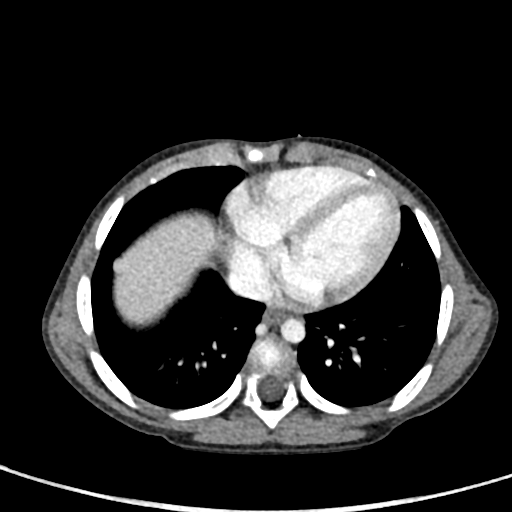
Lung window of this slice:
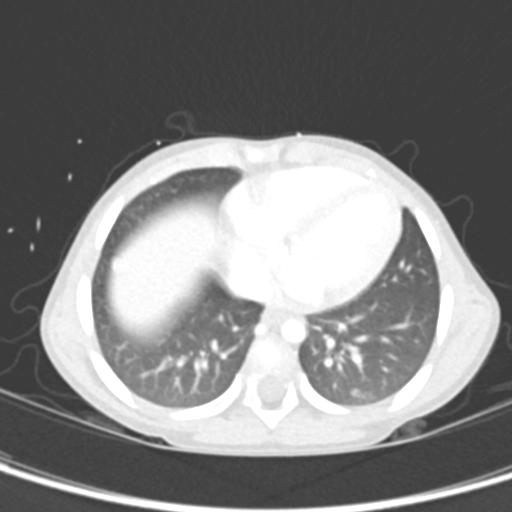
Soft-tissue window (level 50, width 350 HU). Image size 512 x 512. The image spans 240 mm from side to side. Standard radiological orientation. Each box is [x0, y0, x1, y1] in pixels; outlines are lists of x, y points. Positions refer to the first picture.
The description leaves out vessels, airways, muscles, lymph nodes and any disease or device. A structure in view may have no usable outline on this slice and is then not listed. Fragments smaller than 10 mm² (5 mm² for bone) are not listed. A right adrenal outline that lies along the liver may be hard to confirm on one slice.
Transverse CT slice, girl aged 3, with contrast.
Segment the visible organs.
- Right lung: outline 206,166 232,166 242,172 242,177 215,209 192,206 173,211 153,222 114,258 111,263 114,311 130,330 150,330 166,318 191,292 201,274 207,271 215,272 234,295 259,302 264,309 245,360 226,390 200,405 164,407 133,393 102,355 92,314 92,275 114,222 134,196 175,172; 43.7 cm²
- Liver: outline 190,207 207,209 216,216 220,230 219,250 199,269 190,290 161,323 135,331 122,321 113,303 113,280 126,268 125,251 152,224; 18.5 cm²
- Heart: outline 316,165 355,172 377,182 392,194 398,207 399,229 387,257 355,294 319,309 299,312 282,304 238,295 226,283 219,260 223,244 220,211 224,200 249,178; 46.3 cm²
- Spinal canal: [258, 376, 285, 402]
- Esophagus: [263, 309, 286, 325]
- Left lung: outline 405,207 421,229 439,277 439,310 431,347 414,375 391,395 362,405 335,403 311,385 298,360 298,348 308,332 306,317 351,300 370,284 398,241 with a hole 349,345 355,346 362,356 360,366 351,359; 33.5 cm²
- Bones: [76, 278, 91, 332]; outline 93,353 99,355 103,359 115,376 125,387 131,398 131,405 119,398 102,380 94,366 91,356; outline 118,199 122,200 121,207 105,238 101,244 97,245 96,233 100,222 108,209; outline 237,378 239,378 241,382 239,391 229,404 217,413 192,419 178,419 174,416 178,412 202,406 212,402 221,396; outline 253,376 256,377 255,389 260,402 260,407 265,411 279,410 283,406 283,402 288,389 291,386 295,391 296,403 273,426 268,425 245,402 248,381; [249, 150, 261, 160]; [259, 344, 277, 363]; outline 303,378 319,396 340,407 343,411 341,413 332,413 325,411 311,403 303,394 300,388 301,381; outline 426,366 430,368 430,372 420,390 405,405 398,409 392,409 392,405 398,393; [416, 211, 439, 254]; [438, 287, 453, 340]
- Skin surface: outline 292,136 323,136 365,148 402,172 435,205 487,287 497,309 495,333 475,372 444,403 404,423 380,441 360,449 333,453 232,455 190,451 133,429 101,411 58,370 42,334 42,320 50,293 90,213 125,174 149,156 171,146 210,138 266,141